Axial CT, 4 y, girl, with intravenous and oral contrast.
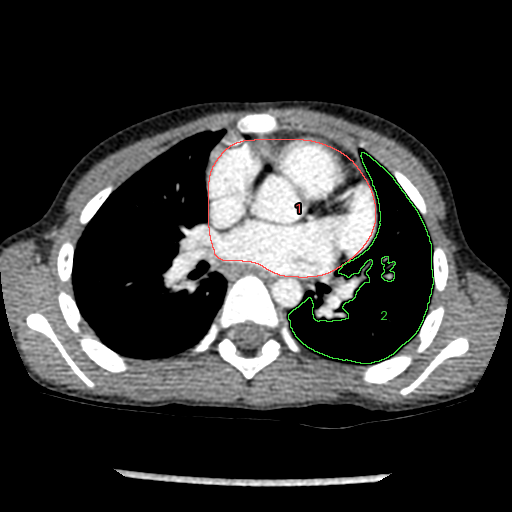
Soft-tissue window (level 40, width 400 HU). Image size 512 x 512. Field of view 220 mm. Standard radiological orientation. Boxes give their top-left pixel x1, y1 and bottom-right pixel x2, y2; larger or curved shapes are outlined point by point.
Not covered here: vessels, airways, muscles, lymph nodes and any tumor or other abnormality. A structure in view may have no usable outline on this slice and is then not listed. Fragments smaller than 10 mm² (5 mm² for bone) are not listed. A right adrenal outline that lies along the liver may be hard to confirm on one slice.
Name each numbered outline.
1: heart
2: left lung
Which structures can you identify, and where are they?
Right lung: outline [220, 131, 223, 134, 209, 151, 203, 174, 206, 219, 190, 226, 178, 226, 181, 236, 176, 242, 177, 251, 161, 277, 162, 289, 167, 294, 184, 291, 190, 295, 211, 274, 217, 273, 225, 280, 221, 304, 204, 334, 180, 351, 150, 358, 120, 353, 101, 339, 78, 307, 72, 275, 78, 242, 110, 195, 135, 173, 187, 138, 202, 132]; x1=190 y1=262 x2=207 y2=279. Heart at outline [254, 139, 319, 142, 340, 151, 357, 166, 373, 195, 375, 223, 366, 243, 347, 262, 322, 275, 298, 277, 279, 275, 250, 261, 222, 260, 214, 254, 208, 227, 210, 171, 230, 145]. The esophagus is at x1=233 y1=264 x2=251 y2=278. Vertebral canal: x1=235 y1=323 x2=263 y2=348. The left lung is at outline [361, 152, 369, 155, 393, 177, 417, 210, 431, 243, 433, 277, 427, 309, 416, 333, 393, 354, 371, 363, 332, 358, 314, 351, 295, 336, 288, 319, 288, 314, 308, 297, 312, 300, 312, 313, 316, 320, 347, 318, 343, 304, 355, 296, 364, 282, 369, 281, 366, 271, 372, 263, 370, 259, 358, 273, 349, 277, 338, 273, 343, 264, 369, 247, 380, 224, 378, 199] with a hole [385, 256, 388, 263, 395, 263, 389, 270, 394, 273, 390, 281, 381, 276, 384, 272, 381, 259]. The bone is at outline [33, 313, 38, 313, 46, 319, 58, 341, 63, 346, 65, 352, 79, 370, 93, 383, 93, 385, 89, 386, 73, 371, 59, 349, 48, 336, 37, 330, 32, 329, 27, 324, 28, 316]; x1=57 y1=244 x2=73 y2=280; x1=58 y1=293 x2=79 y2=331; x1=80 y1=188 x2=110 y2=222; outline [85, 339, 95, 340, 112, 351, 121, 360, 124, 369, 121, 371, 113, 372, 96, 363, 82, 349, 82, 341]; x1=197 y1=326 x2=216 y2=350; outline [225, 339, 229, 340, 233, 344, 235, 347, 235, 354, 245, 359, 253, 359, 259, 357, 262, 354, 261, 352, 263, 346, 270, 340, 273, 340, 279, 344, 277, 350, 278, 354, 275, 357, 275, 359, 259, 369, 250, 378, 247, 378, 238, 368, 224, 359, 221, 355, 219, 350, 219, 344]; x1=221 y1=276 x2=277 y2=327; x1=238 y1=114 x2=275 y2=132; x1=282 y1=328 x2=297 y2=351; outline [402, 356, 409, 358, 409, 363, 402, 371, 391, 379, 381, 383, 369, 382, 366, 380, 367, 373, 370, 368, 387, 360]; outline [396, 173, 399, 173, 404, 176, 418, 191, 425, 205, 424, 212, 414, 203, 402, 187, 395, 175]; outline [458, 338, 464, 338, 467, 341, 468, 348, 465, 352, 460, 355, 447, 357, 439, 363, 411, 391, 406, 394, 401, 393, 401, 391, 404, 388, 412, 384, 424, 372, 436, 356, 450, 342]; outline [440, 307, 443, 310, 443, 315, 438, 329, 429, 345, 422, 351, 419, 351, 419, 347, 422, 342, 420, 335, 422, 326, 426, 318, 433, 311]; x1=434 y1=249 x2=448 y2=289. The body surface (skin) is at outline [274, 100, 325, 101, 370, 112, 411, 134, 435, 157, 449, 182, 469, 244, 510, 289, 510, 303, 493, 350, 472, 388, 444, 403, 398, 412, 341, 405, 243, 411, 188, 406, 97, 405, 72, 399, 39, 383, 22, 359, 1, 305, 4, 301, 0, 281, 1, 238, 36, 220, 50, 205, 76, 164, 95, 146, 120, 130, 152, 116, 195, 104].